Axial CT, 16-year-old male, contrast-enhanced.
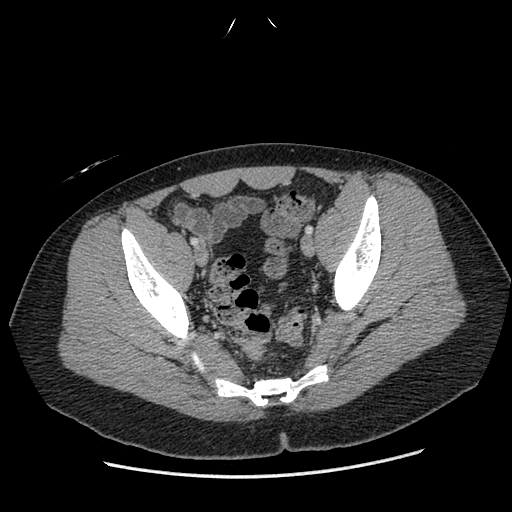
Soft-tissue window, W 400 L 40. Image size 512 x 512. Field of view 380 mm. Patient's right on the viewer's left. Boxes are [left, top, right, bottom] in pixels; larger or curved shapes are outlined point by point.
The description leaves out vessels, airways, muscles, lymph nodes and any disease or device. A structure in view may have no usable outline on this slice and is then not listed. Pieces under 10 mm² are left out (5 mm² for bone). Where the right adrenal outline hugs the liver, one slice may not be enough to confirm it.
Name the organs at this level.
Small bowel and large bowel.
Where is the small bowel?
Outline 231,196 253,196 263,200 265,205 259,211 247,214 237,227 229,227 218,241 209,241 172,221 173,209 180,201 187,202 191,207 200,206 209,212 216,203 223,203; area 13.5 cm².
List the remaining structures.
- Large bowel: outline 237,252 247,260 246,271 251,284 260,295 261,304 268,307 274,317 293,304 304,305 302,341 299,347 272,340 267,345 269,355 266,358 251,360 243,354 214,311 209,296 213,285 209,281 212,265 216,258; outline 291,189 302,190 314,198 317,208 312,215 297,226 288,242 286,272 281,278 271,283 262,269 265,257 261,215 282,193; area 46.4 cm²
- Bone: outline 125,229 135,238 152,267 181,296 188,318 187,332 183,337 178,337 169,332 141,304 134,293 129,282 121,241 122,232; outline 318,366 325,366 327,380 305,385 289,402 281,400 281,398 287,393 285,391 262,394 261,398 267,400 267,402 262,406 256,405 250,398 244,395 221,396 218,394 218,386 216,383 217,379 229,381 247,390 252,390 255,383 262,380 288,378 293,382 296,382; outline 370,197 375,199 378,207 380,227 378,267 368,288 358,302 352,308 345,310 335,298 335,273 354,240 366,202
- Body surface (skin): outline 259,142 311,144 376,154 434,176 462,199 510,275 510,293 499,332 477,382 435,412 380,439 351,447 287,452 245,461 186,461 157,455 106,439 56,411 32,379 18,349 11,323 26,276 48,237 87,202 135,174 195,152